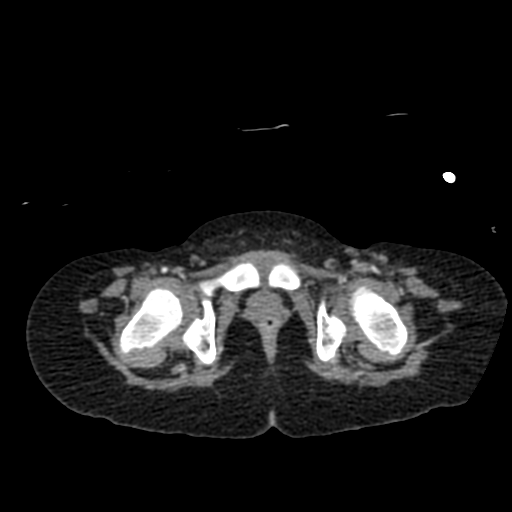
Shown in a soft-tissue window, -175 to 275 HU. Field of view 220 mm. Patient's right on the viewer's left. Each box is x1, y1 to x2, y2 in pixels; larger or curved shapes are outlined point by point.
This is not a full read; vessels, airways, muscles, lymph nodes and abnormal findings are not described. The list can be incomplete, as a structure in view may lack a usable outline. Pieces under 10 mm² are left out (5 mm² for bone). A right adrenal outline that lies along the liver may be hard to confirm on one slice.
Transverse CT slice, female under 2 years old, with intravenous and oral contrast.
Anatomy:
Urinary bladder: x1=246 y1=290 x2=281 y2=307. Rectum: x1=258 y1=316 x2=281 y2=364. Right proximal femur at outline [154, 288, 164, 288, 175, 293, 182, 307, 183, 315, 181, 321, 153, 346, 149, 348, 134, 348, 126, 353, 122, 353, 120, 349, 120, 334, 127, 322, 141, 307, 145, 297]. The left proximal femur is at outline [361, 285, 369, 287, 390, 304, 404, 324, 408, 334, 407, 341, 398, 354, 390, 355, 376, 347, 363, 334, 354, 320, 348, 306, 348, 299, 352, 291]. Other bones at outline [204, 300, 208, 300, 210, 302, 214, 316, 214, 344, 216, 354, 214, 359, 210, 363, 204, 363, 197, 356, 196, 353, 185, 343, 183, 339, 184, 334, 192, 323, 197, 318, 201, 320, 204, 317, 204, 306, 202, 303]; outline [242, 265, 249, 266, 254, 270, 258, 278, 256, 285, 245, 287, 237, 291, 232, 291, 222, 284, 218, 283, 214, 286, 209, 295, 205, 293, 202, 288, 202, 285, 204, 283, 212, 283, 219, 278, 224, 277, 228, 273]; x1=270 y1=265 x2=299 y2=289; x1=316 y1=303 x2=345 y2=361. Skin surface: outline [248, 211, 288, 212, 319, 224, 350, 244, 387, 242, 439, 249, 464, 256, 484, 268, 503, 290, 506, 308, 491, 354, 469, 394, 456, 404, 415, 417, 350, 431, 316, 436, 272, 432, 244, 438, 216, 438, 147, 431, 85, 415, 64, 405, 44, 386, 30, 360, 26, 326, 36, 295, 53, 274, 74, 260, 99, 252, 169, 246, 213, 219].